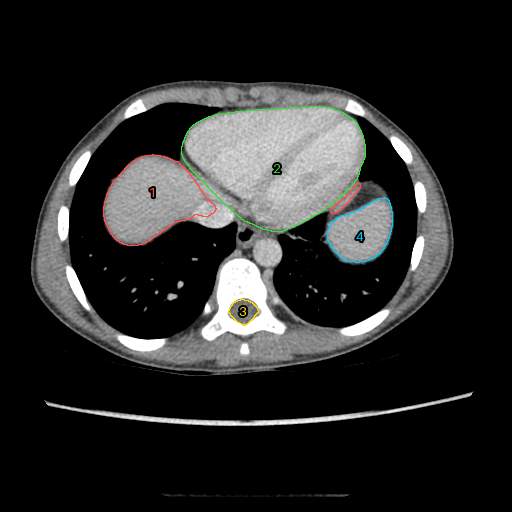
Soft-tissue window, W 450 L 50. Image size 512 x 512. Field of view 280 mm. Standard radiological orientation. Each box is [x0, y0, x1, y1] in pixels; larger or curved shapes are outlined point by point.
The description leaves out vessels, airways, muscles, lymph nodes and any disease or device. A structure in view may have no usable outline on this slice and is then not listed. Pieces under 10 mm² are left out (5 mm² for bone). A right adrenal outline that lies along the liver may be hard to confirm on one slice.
CT, axial slice, 8 y, male, with intravenous and oral contrast.
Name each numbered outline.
1: liver
2: heart
3: spinal canal
4: spleen
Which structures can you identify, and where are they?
Right lung: outline 162,104 206,106 213,112 197,119 185,130 177,156 161,151 138,153 107,181 99,209 103,229 121,248 143,248 186,222 213,230 231,225 233,248 218,263 211,292 200,312 186,327 165,337 137,337 111,325 88,298 72,264 70,210 78,181 103,142 124,121 with a hole 169,291 177,292 179,297 164,302 163,298
Liver: outline 152,154 178,161 216,209 208,216 195,214 189,219 177,221 145,243 123,244 112,236 104,221 106,194 128,164; outline 357,182 360,184 360,187 349,201 337,212 330,212 330,209 344,197
Heart: outline 308,106 330,107 352,118 363,135 365,157 357,179 338,199 293,227 271,231 244,221 206,186 182,157 181,146 187,131 208,116
Spinal canal: [228, 299, 258, 325]
Esophagus: [237, 223, 256, 250]
Left lung: outline 360,119 382,134 403,161 415,200 415,239 405,274 383,306 349,325 319,325 291,309 276,289 274,272 284,255 278,238 285,235 292,240 307,242 296,229 322,216 323,229 319,241 341,264 367,266 387,251 394,235 396,212 385,187 375,179 362,179 360,176 366,159 366,140
Spleen: outline 384,197 389,200 392,211 391,231 384,248 375,257 366,261 355,262 341,258 327,240 327,230 331,223 341,215 353,212 378,198
Bones: [57, 207, 68, 239]; outline 68,266 73,270 77,277 83,291 85,301 89,307 88,309 79,301 69,284 66,276 66,268; outline 86,152 89,153 87,163 76,182 70,184 69,174 71,169 77,160; [119, 335, 163, 351]; [125, 100, 145, 117]; outline 236,258 248,260 257,268 266,288 265,303 271,314 283,324 282,333 267,330 258,330 247,334 225,331 211,340 202,335 202,329 218,311 219,305 216,295 220,271 227,262 with a hole 243,297 254,301 262,312 246,324 241,324 228,315 230,304; [240, 344, 249, 354]; outline 383,310 387,311 387,315 381,322 370,330 355,336 348,336 342,333 343,329 353,326; [346, 100, 363, 115]; [391, 136, 412, 162]; [411, 237, 424, 269]; [415, 182, 426, 211]
Skin surface: outline 189,80 278,81 330,86 363,99 403,131 434,171 451,219 451,261 443,280 427,301 388,332 343,355 280,369 229,374 149,369 102,349 59,320 39,297 31,275 38,217 56,174 80,140 125,99 146,88